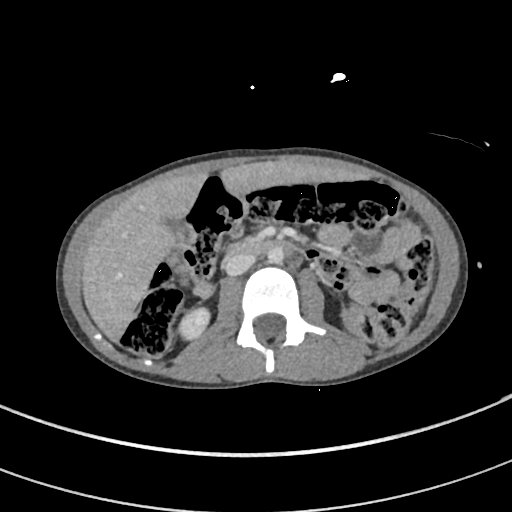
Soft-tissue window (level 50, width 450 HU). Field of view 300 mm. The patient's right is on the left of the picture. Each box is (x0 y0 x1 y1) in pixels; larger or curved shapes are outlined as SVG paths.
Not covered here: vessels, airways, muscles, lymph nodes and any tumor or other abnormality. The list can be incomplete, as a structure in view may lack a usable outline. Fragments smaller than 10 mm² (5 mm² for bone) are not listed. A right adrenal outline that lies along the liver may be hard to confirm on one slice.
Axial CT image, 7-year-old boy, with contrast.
Anatomy:
- Liver: outline M200 173L205 177L186 213L181 218L164 215L160 219L161 226L174 238V242L156 263L119 337L111 340L94 321L83 293V262L93 236L122 203L146 186Z; outline M274 161L329 166L358 172L367 177L279 183L257 187L242 193H233L221 175V172L229 167Z
- Gallbladder: (162 217 191 237)
- Duodenum: (227 240 295 255)
- Small intestine: outline M177 238L189 239L188 244L180 248L181 262L186 268L189 277V284L186 286L180 284V277L174 271L170 262L165 258L166 254L173 246Z; (192 281 213 299); outline M402 219L414 222L419 233L402 254L405 262L402 270L392 261L383 266L399 277L400 284L396 293L386 300H376L372 303L356 302L350 297L348 290L360 274L363 264L361 257L349 244L334 247L321 242L317 236L318 230L344 226L363 232L377 229L385 231Z
- Large intestine: outline M162 260L169 264L174 273L170 283L179 287L185 297L172 324V340L168 349L159 357H151L130 351L121 346L118 341L136 311L156 266Z; outline M212 174H217L234 195L284 184L376 180L396 188L407 201L408 208L397 219L368 231L350 223L295 225L259 223L246 218L236 231L221 239L212 275L195 282L182 258V248L190 243L193 236L185 218L205 179Z; outline M303 247L314 248L334 256L346 263L351 264L358 270V273L345 289L338 291L322 277L316 265L302 253L301 248Z; outline M423 234L428 235L433 243L431 278L404 336L394 345L384 349L348 330L342 322L344 309L349 306H370L390 301L396 296L405 279L404 271L407 263L404 253Z
- Right kidney: (180 307 209 339)
- Skeleton: (94 334 99 339); outline M269 268L281 270L292 278L297 293L300 317L308 324L325 331L323 334L306 331L297 345H284L287 332L286 318L282 314L266 312L254 317L252 328L256 341L273 353L274 367L270 372L266 370V355L263 352L254 347H243L237 342L244 319L242 300L246 283L255 273Z
- Outer skin contour: outline M286 147L322 148L365 159L421 187L449 213L465 245L467 282L457 313L433 342L396 365L344 383H257L225 389H193L152 383L122 373L98 359L77 340L58 304L56 266L68 229L92 202L143 174L189 156L240 148Z